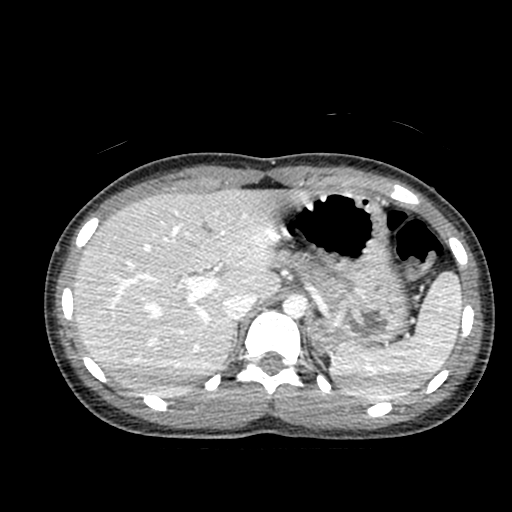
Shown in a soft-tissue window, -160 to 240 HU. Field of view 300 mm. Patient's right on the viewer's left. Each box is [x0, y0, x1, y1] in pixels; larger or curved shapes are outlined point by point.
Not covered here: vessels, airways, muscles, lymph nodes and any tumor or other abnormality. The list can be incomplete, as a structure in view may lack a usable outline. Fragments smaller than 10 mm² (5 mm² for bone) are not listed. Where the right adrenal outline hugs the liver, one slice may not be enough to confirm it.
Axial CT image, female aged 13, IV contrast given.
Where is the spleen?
Outline 447,270 454,272 459,280 461,307 455,342 441,367 419,389 391,400 363,399 338,389 330,376 330,362 335,350 345,344 357,344 367,351 382,350 409,339 416,330 428,291 436,278.
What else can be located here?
Spinal canal: [260, 351, 282, 375]
Liver: outline 308,189 315,190 316,195 290,204 274,222 273,270 279,278 279,289 263,298 253,292 234,292 222,298 222,312 237,325 227,357 196,391 168,397 130,389 116,383 93,360 78,331 74,285 86,246 111,216 140,200 166,193
Stomach: outline 323,190 346,191 372,198 386,216 389,250 407,295 409,321 401,336 383,348 365,349 357,342 348,342 336,347 329,356 319,354 312,344 312,327 322,317 331,318 329,309 338,306 350,287 310,253 274,247 275,225 283,212 294,204 314,198
Pancreas: outline 279,248 299,251 312,256 345,282 348,289 339,303 334,307 330,307 317,287 297,269 289,266 277,268 275,266 276,258 274,250
Large intestine: outline 391,207 407,210 422,218 433,228 442,243 442,253 435,260 429,272 414,284 406,281 403,268 395,255 394,245 387,226 386,211
Right adrenal gland: [230, 327, 237, 352]
Bones: [61, 288, 73, 319]; outline 93,218 96,218 98,221 94,232 83,245 78,246 76,244 76,238 79,231 88,221; [83, 357, 106, 381]; [139, 394, 166, 410]; [205, 374, 220, 390]; outline 269,311 282,315 297,327 300,353 291,366 302,384 281,383 270,394 260,382 244,381 237,376 249,364 254,364 269,376 290,367 284,363 285,358 273,350 264,352 255,360 244,357 248,352 245,340 250,326 258,316; [317, 375, 330, 393]; [367, 401, 391, 417]; outline 396,184 411,192 417,198 418,202 412,204 393,198 391,194; [426, 370, 448, 393]; outline 452,237 460,242 466,253 467,261 464,264 461,264 457,260 450,247 449,240; [461, 305, 474, 336]
Skin surface: outline 187,152 233,152 265,159 302,152 354,154 386,162 412,174 453,205 481,245 491,277 495,306 489,359 462,407 441,424 416,433 337,439 287,436 269,430 231,438 156,436 142,434 132,428 114,427 93,415 67,385 48,342 44,324 44,282 52,251 72,217 105,186 142,164